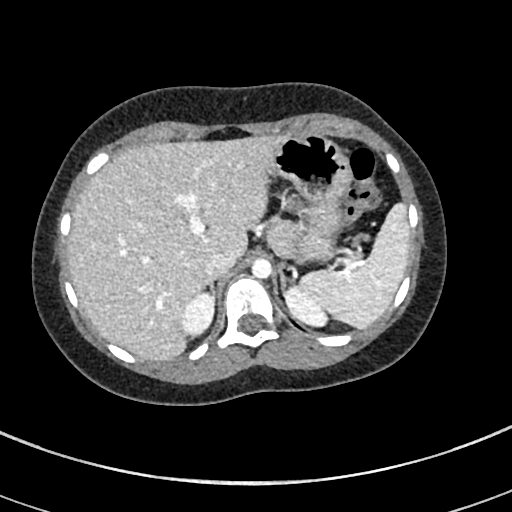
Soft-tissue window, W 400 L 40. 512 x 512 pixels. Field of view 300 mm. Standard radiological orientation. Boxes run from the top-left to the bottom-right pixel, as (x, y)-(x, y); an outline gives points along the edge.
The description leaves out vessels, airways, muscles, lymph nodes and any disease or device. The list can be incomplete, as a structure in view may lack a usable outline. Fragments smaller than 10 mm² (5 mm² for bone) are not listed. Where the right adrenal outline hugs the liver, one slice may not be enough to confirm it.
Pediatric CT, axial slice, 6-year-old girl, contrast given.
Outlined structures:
[{"structure": "vertebral canal", "location": ["outline (246, 313) (258, 314) (261, 318) (262, 326) (260, 330) (254, 334) (245, 333) (240, 328) (240, 318)"]},
{"structure": "liver", "location": ["outline (286, 134) (273, 149) (265, 208) (260, 219) (247, 230) (244, 253) (221, 277) (207, 276) (181, 308) (179, 327) (185, 339) (184, 350) (170, 359) (149, 360) (103, 338) (78, 298) (67, 261) (72, 217) (90, 178) (112, 158) (137, 146)"]},
{"structure": "spleen", "location": ["outline (396, 202) (405, 205) (408, 219) (409, 247) (405, 271) (389, 305) (371, 324) (359, 329) (331, 316) (298, 281) (313, 271) (349, 272) (360, 268) (368, 260) (378, 230)"]},
{"structure": "stomach", "location": ["outline (302, 134) (320, 134) (334, 141) (341, 148) (349, 171) (333, 253) (325, 261) (317, 263) (297, 261) (301, 224) (307, 205) (298, 189) (272, 168) (278, 146) (284, 140)"]},
{"structure": "pancreas", "location": ["outline (278, 218) (287, 218) (293, 220) (300, 227) (296, 241) (295, 256) (292, 259) (279, 257) (274, 253) (266, 242) (264, 236) (266, 228) (271, 221)"]},
{"structure": "small bowel", "location": ["outline (291, 193) (298, 194) (303, 201) (305, 209) (300, 215) (295, 215) (282, 208) (283, 200) (286, 196)"]},
{"structure": "large bowel", "location": ["outline (360, 144) (369, 146) (375, 154) (377, 167) (374, 181) (383, 195) (383, 200) (377, 208) (365, 211) (351, 228) (340, 233) (339, 225) (342, 207) (351, 183) (348, 153) (354, 146)"]},
{"structure": "right adrenal", "location": ["(200, 278)-(215, 296)"]},
{"structure": "left adrenal", "location": ["(278, 268)-(295, 291)"]},
{"structure": "right kidney", "location": ["outline (202, 292) (207, 292) (214, 298) (213, 318) (211, 323) (203, 333) (197, 337) (190, 337) (186, 335) (182, 329) (182, 313) (188, 301)"]},
{"structure": "left kidney", "location": ["outline (294, 285) (300, 286) (326, 312) (328, 320) (324, 326) (313, 327) (307, 325) (299, 320) (289, 310) (285, 302) (284, 293) (288, 288)"]},
{"structure": "bone", "location": ["(60, 214)-(70, 234)", "(65, 283)-(77, 306)", "(87, 153)-(107, 173)", "(109, 345)-(134, 362)", "(189, 344)-(207, 359)", "outline (248, 279) (257, 282) (265, 291) (271, 304) (272, 320) (269, 322) (261, 314) (254, 313) (250, 310) (238, 318) (236, 330) (251, 337) (261, 330) (274, 331) (278, 336) (272, 339) (265, 339) (256, 346) (235, 342) (220, 347) (218, 341) (225, 334) (228, 326) (228, 316) (226, 313) (228, 290) (232, 284) (240, 280)", "(318, 335)-(350, 346)", "(387, 154)-(399, 171)", "(394, 278)-(409, 305)", "(409, 205)-(417, 226)"]},
{"structure": "body surface (skin)", "location": ["outline (279, 82) (324, 84) (355, 96) (390, 126) (427, 168) (443, 211) (447, 258) (443, 287) (426, 328) (415, 344) (388, 367) (360, 379) (320, 389) (265, 391) (205, 405) (160, 405) (128, 399) (100, 387) (82, 374) (52, 340) (39, 316) (32, 289) (32, 246) (38, 216) (67, 152) (101, 115) (144, 92) (173, 86) (257, 86)"]}]